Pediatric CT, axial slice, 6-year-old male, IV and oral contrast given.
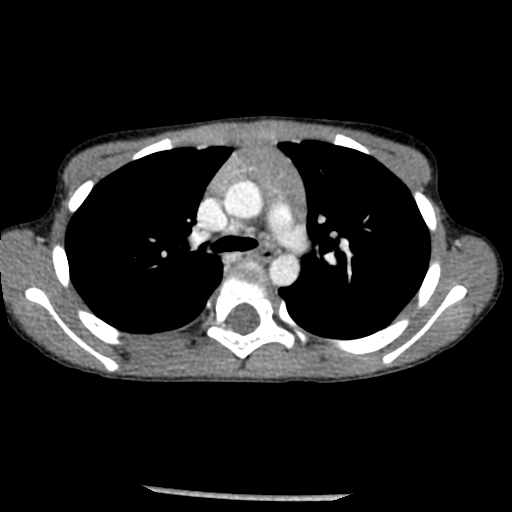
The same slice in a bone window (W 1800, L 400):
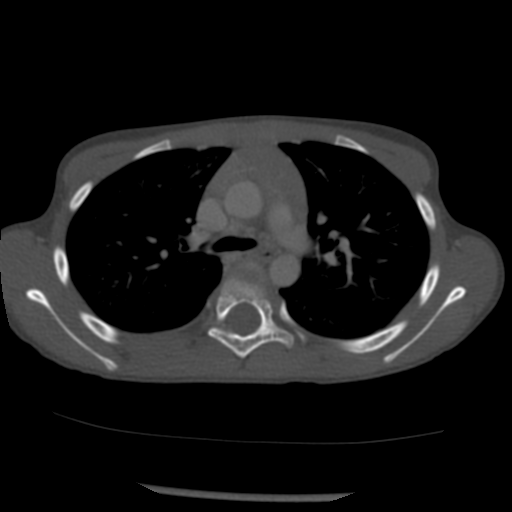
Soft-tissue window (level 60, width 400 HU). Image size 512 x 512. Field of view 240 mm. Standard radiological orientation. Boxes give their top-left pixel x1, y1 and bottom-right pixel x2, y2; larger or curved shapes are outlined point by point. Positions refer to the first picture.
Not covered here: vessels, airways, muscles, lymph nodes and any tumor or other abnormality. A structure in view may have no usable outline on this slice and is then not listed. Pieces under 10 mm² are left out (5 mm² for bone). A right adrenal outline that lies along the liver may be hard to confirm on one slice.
Anatomy:
[{"structure": "right lung", "location": ["outline [212, 146, 229, 148, 230, 153, 207, 183, 195, 212, 195, 221, 185, 239, 191, 252, 204, 243, 215, 243, 222, 266, 219, 283, 200, 312, 179, 327, 134, 333, 111, 325, 88, 306, 70, 277, 65, 246, 70, 220, 101, 180, 130, 162, 165, 150, 204, 150]"]},
{"structure": "thymus", "location": ["outline [251, 145, 270, 146, 278, 150, 292, 164, 301, 181, 306, 199, 307, 207, 303, 220, 297, 217, 286, 200, 268, 193, 256, 180, 251, 178, 239, 179, 218, 196, 212, 197, 204, 194, 230, 154, 234, 150]"]},
{"structure": "spinal canal", "location": ["x1=227 y1=303 x2=259 y2=334"]},
{"structure": "esophagus", "location": ["x1=246 y1=242 x2=279 y2=262"]},
{"structure": "left lung", "location": ["outline [306, 140, 350, 148, 382, 164, 409, 190, 429, 234, 429, 260, 416, 292, 387, 325, 368, 335, 340, 339, 312, 333, 291, 317, 279, 293, 281, 288, 298, 278, 304, 256, 314, 251, 320, 257, 318, 245, 313, 243, 307, 231, 304, 182, 292, 160, 279, 147, 282, 142, 298, 144] with a hole [332, 230, 348, 240, 349, 256, 339, 248, 339, 240, 329, 236] with a hole [328, 251, 336, 257, 333, 265, 321, 257]"]},
{"structure": "bones", "location": ["outline [33, 287, 41, 290, 45, 294, 53, 310, 69, 330, 94, 351, 112, 360, 117, 365, 117, 367, 113, 370, 109, 370, 98, 358, 72, 339, 44, 306, 28, 299, 26, 297, 25, 292, 29, 288]", "x1=53 y1=246 x2=68 y2=285", "x1=68 y1=181 x2=92 y2=211", "outline [81, 311, 93, 315, 112, 327, 117, 332, 116, 339, 118, 342, 109, 343, 95, 335, 85, 326, 80, 319, 79, 313]", "x1=134 y1=139 x2=171 y2=158", "outline [232, 277, 249, 284, 256, 284, 262, 289, 263, 296, 271, 305, 272, 320, 278, 327, 293, 336, 293, 343, 290, 347, 278, 341, 270, 341, 260, 345, 244, 357, 240, 357, 208, 335, 207, 332, 210, 328, 217, 327, 245, 336, 253, 332, 260, 324, 260, 316, 257, 310, 246, 301, 235, 305, 224, 319, 218, 322, 216, 316, 217, 299, 224, 283]", "x1=279 y1=302 x2=294 y2=324", "x1=297 y1=332 x2=304 y2=340", "x1=334 y1=134 x2=368 y2=152", "outline [402, 320, 406, 320, 407, 324, 401, 333, 390, 342, 374, 351, 356, 354, 346, 351, 338, 345, 339, 341, 350, 341, 364, 338]", "outline [456, 285, 463, 286, 466, 289, 466, 292, 463, 297, 446, 307, 431, 325, 416, 340, 390, 362, 385, 363, 383, 360, 384, 356, 396, 350, 409, 341, 428, 322, 441, 305, 450, 290]", "x1=415 y1=192 x2=436 y2=229", "outline [435, 263, 438, 264, 440, 269, 438, 282, 428, 300, 423, 305, 420, 306, 420, 288, 428, 270]"]},
{"structure": "skin surface", "location": ["outline [266, 115, 371, 123, 404, 132, 427, 147, 435, 160, 439, 192, 445, 207, 456, 220, 486, 238, 501, 261, 502, 283, 497, 299, 470, 333, 447, 350, 413, 367, 366, 379, 329, 383, 114, 379, 62, 365, 42, 354, 17, 333, 1, 303, 1, 229, 30, 220, 47, 207, 59, 168, 70, 151, 91, 138, 120, 130]"]}]